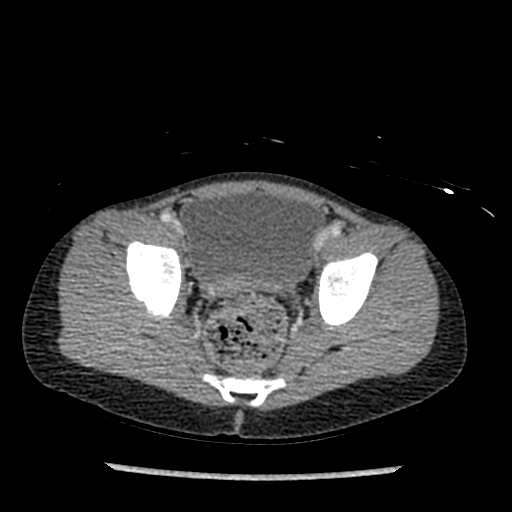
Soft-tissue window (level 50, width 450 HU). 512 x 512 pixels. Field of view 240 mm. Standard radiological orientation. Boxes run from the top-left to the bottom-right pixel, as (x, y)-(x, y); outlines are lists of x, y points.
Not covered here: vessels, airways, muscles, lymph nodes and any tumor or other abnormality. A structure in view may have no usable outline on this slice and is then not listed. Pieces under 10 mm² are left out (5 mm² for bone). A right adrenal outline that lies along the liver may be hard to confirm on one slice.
Pediatric CT, axial slice, 3 y, girl, with intravenous and oral contrast.
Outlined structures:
Urinary bladder at outline (250, 190) (294, 197) (324, 211) (324, 222) (314, 237) (309, 267) (303, 277) (288, 289) (261, 285) (251, 275) (240, 272) (199, 281) (190, 264) (180, 220) (182, 204) (193, 198). Rectum: outline (254, 294) (270, 296) (283, 304) (288, 315) (288, 333) (278, 359) (271, 366) (256, 374) (243, 376) (212, 363) (198, 347) (198, 333) (214, 313). The bones are at outline (135, 241) (146, 245) (170, 248) (178, 256) (181, 272) (180, 286) (177, 298) (167, 317) (163, 314) (154, 315) (143, 301) (136, 298) (130, 287) (126, 269) (127, 249); outline (205, 374) (222, 378) (234, 378) (237, 380) (276, 380) (278, 378) (282, 378) (285, 385) (273, 389) (266, 395) (264, 400) (259, 405) (252, 405) (250, 403) (258, 395) (256, 392) (247, 393) (231, 390) (229, 394) (234, 400) (229, 402) (222, 397) (221, 392) (215, 386) (204, 380) (203, 376); outline (367, 252) (372, 254) (377, 262) (363, 303) (354, 316) (344, 323) (338, 325) (326, 323) (319, 307) (319, 282) (324, 268) (331, 262) (351, 259). Skin surface: outline (238, 171) (277, 173) (312, 182) (411, 229) (447, 271) (461, 300) (466, 353) (456, 377) (434, 395) (400, 411) (328, 433) (287, 439) (248, 439) (171, 431) (115, 415) (43, 384) (26, 361) (22, 321) (35, 278) (54, 245) (81, 220) (106, 206) (197, 178).